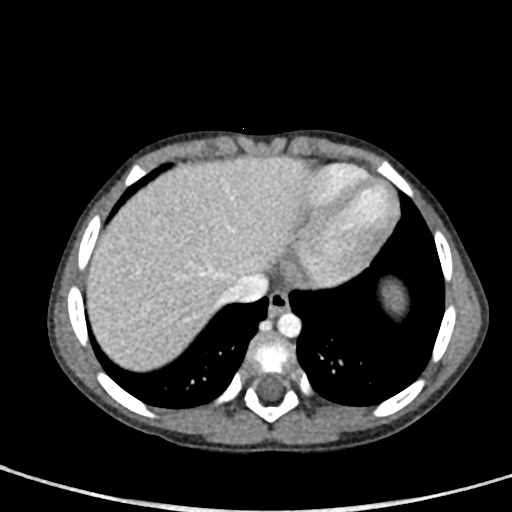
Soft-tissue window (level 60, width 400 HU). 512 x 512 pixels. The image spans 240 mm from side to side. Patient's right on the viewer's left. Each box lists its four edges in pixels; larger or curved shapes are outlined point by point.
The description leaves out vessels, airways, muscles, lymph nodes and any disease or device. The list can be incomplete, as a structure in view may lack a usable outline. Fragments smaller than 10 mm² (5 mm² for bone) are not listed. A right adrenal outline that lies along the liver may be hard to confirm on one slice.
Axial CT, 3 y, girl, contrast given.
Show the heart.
Outline (338, 162) (356, 165) (386, 180) (399, 203) (397, 221) (375, 256) (351, 277) (327, 287) (297, 287) (284, 278) (280, 265) (302, 218) (310, 183) (321, 167).
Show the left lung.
Outline (402, 195) (413, 203) (431, 235) (443, 278) (443, 314) (431, 353) (420, 373) (407, 386) (381, 401) (367, 405) (332, 401) (312, 386) (298, 359) (297, 344) (303, 320) (293, 311) (290, 295) (295, 291) (332, 290) (351, 284) (365, 274) (402, 217) with a hole (387, 270) (400, 273) (413, 295) (412, 313) (401, 326) (386, 321) (373, 301) (375, 278).
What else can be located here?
Liver: outline (244, 158) (310, 159) (318, 164) (305, 187) (302, 210) (281, 259) (271, 268) (245, 275) (232, 283) (220, 295) (190, 341) (169, 361) (145, 371) (118, 364) (97, 342) (89, 316) (87, 283) (96, 243) (131, 198) (171, 170) (197, 162); left=378, top=276, right=409, bottom=321
Right lung: outline (262, 298) (267, 299) (266, 316) (258, 323) (239, 367) (225, 389) (206, 403) (184, 408) (150, 405) (121, 387) (105, 371) (96, 354) (97, 347) (113, 363) (130, 372) (157, 371) (177, 359) (224, 307) (248, 304); outline (156, 170) (158, 171) (158, 173) (154, 177) (140, 186) (117, 208) (120, 200) (130, 188)
Spinal canal: left=257, top=375, right=285, bottom=401
Esophagus: left=269, top=291, right=288, bottom=317
Skeleton: left=68, top=287, right=86, bottom=344; outline (96, 216) (99, 219) (98, 234) (87, 262) (81, 268) (78, 263) (80, 243) (89, 223); outline (101, 373) (107, 376) (124, 391) (141, 402) (145, 409) (153, 416) (151, 417) (132, 411) (114, 399) (100, 383) (98, 376); left=126, top=166, right=145, bottom=184; left=218, top=374, right=240, bottom=401; outline (250, 388) (255, 393) (258, 403) (265, 408) (278, 407) (283, 402) (286, 394) (290, 391) (292, 391) (295, 394) (297, 403) (273, 421) (268, 421) (247, 405) (245, 396); left=254, top=343, right=288, bottom=372; left=300, top=374, right=308, bottom=392; outline (418, 381) (423, 382) (420, 390) (414, 398) (403, 407) (393, 413) (383, 416) (379, 416) (374, 413) (378, 407) (386, 400); outline (384, 162) (386, 162) (404, 180) (411, 190) (411, 195) (398, 187) (378, 170) (378, 168); outline (451, 306) (455, 312) (455, 321) (452, 333) (442, 355) (437, 360) (434, 360) (433, 351) (440, 326) (444, 314) (447, 309); outline (437, 232) (439, 232) (443, 236) (450, 250) (452, 269) (451, 276) (449, 279) (447, 279) (444, 275) (438, 254) (435, 241) (435, 235)
Outer skin contour: outline (198, 130) (256, 135) (290, 130) (340, 132) (384, 150) (429, 191) (447, 215) (473, 265) (488, 312) (487, 329) (477, 354) (461, 378) (432, 409) (390, 437) (353, 449) (325, 453) (264, 452) (257, 455) (214, 453) (173, 445) (115, 419) (68, 378) (56, 360) (48, 337) (48, 302) (56, 270) (78, 219) (110, 177) (139, 150) (163, 138)